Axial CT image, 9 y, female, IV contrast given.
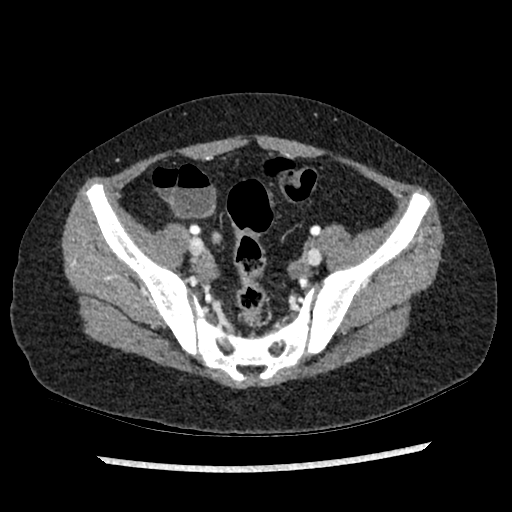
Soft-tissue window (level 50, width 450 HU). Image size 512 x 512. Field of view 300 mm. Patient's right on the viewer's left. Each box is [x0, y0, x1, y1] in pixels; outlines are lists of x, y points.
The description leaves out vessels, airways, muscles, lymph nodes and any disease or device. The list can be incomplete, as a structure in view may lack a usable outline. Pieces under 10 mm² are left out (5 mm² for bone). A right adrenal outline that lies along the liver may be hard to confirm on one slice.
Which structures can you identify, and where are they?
| Organ or tissue | Where |
|---|---|
| Large intestine | outline 187,161 196,164 210,178 215,187 216,207 214,213 209,217 176,217 170,204 157,193 152,184 151,172 155,166 174,167; outline 248,177 257,178 264,184 274,209 271,225 259,239 265,254 265,265 256,282 265,291 265,298 263,304 254,309 243,309 236,301 241,283 233,262 235,233 225,205 228,189; [261, 155, 318, 203] |
| Rectum | [242, 311, 261, 325] |
| Gonads (ovaries) | [196, 252, 218, 281]; [287, 261, 310, 278] |
| Skeleton | outline 94,184 103,187 110,207 137,248 184,283 193,322 198,318 195,297 205,310 203,318 209,324 226,336 244,339 263,338 292,323 300,313 302,300 313,289 308,312 309,329 324,280 372,255 395,229 415,193 425,196 430,204 408,244 359,285 342,320 321,350 316,353 307,350 309,329 303,353 293,365 284,366 271,377 263,379 260,375 267,369 265,364 237,364 235,368 244,378 238,381 221,368 208,366 198,351 192,354 182,347 143,280 105,240 86,194 with a hole 225,336 235,348 230,356 224,356 215,344 216,338 220,340 with a hole 281,339 285,341 286,348 277,358 272,357 267,348 273,341 |
| Outer skin contour | outline 241,92 300,96 343,110 421,158 457,192 483,233 497,287 497,310 489,344 480,364 466,379 423,403 369,423 318,433 275,436 217,435 111,415 65,399 37,379 14,336 10,309 22,238 51,188 79,158 138,122 190,100 |